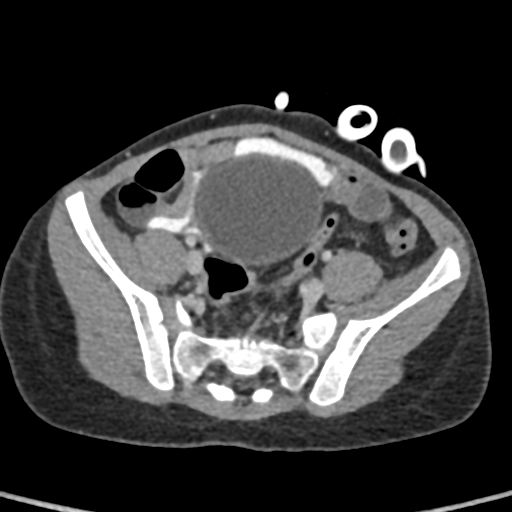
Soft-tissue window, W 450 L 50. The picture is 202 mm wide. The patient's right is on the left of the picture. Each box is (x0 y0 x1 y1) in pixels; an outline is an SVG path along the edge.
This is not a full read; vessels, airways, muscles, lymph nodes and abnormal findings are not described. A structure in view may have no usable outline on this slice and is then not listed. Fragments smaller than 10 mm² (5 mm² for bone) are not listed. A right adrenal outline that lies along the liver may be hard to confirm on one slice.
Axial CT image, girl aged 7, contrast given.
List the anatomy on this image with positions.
Small intestine: outline M256 136L273 138L333 165L337 169L329 184L331 199H324L317 182L302 166L276 155L254 153L219 163L199 182L194 203L195 218L199 231L212 248L210 252L204 250L195 235L137 227L127 222L118 211L116 195L119 184L156 151Z. Large intestine at outline M332 212L339 214L337 221L320 248L313 267L291 286L284 299L279 300L265 291L241 293L233 296L226 305L231 312L226 316L212 303L206 292L201 268L202 260L206 255L241 264L253 270L260 283H267L292 269L295 259L306 247L324 219Z; (332 170 391 221); (384 216 417 255). Urinary bladder: outline M245 156H270L298 166L314 181L321 198L320 218L311 235L294 252L271 263H246L222 254L206 239L198 222L196 199L203 180L219 166Z. The bones are at outline M79 191L83 193L92 225L116 265L129 280L157 300L162 313L160 323L167 332L173 382L168 390L157 388L147 378L130 308L120 289L88 251L74 227L65 201Z; outline M328 313H332L336 319L333 333L320 349L312 350L317 355V364L300 387L288 389L282 386L278 373L266 364L255 373L238 374L222 359H215L192 379L184 377L176 369L174 346L182 331L188 330L208 339L241 341L246 338L249 344L252 341L256 344L263 341L282 346L288 343L300 346L305 343L302 328L304 320Z; (176 301 190 326); (207 383 234 400); (252 389 272 402); outline M446 248L453 250L457 256L459 277L405 308L378 329L358 356L346 380L343 394L338 400L328 405H320L312 401L310 394L348 322L381 316L408 298L425 281Z. The skin surface is at outline M228 104H258L266 108L320 114L342 138L357 140L369 147L385 170L410 176L436 192L457 213L473 239L481 264L489 302L493 350L485 394L466 419L437 433L387 445L349 451L268 453L234 447L168 449L104 441L59 429L39 417L26 404L1 359L0 277L1 260L12 248L28 219L63 184L127 146L181 118Z.